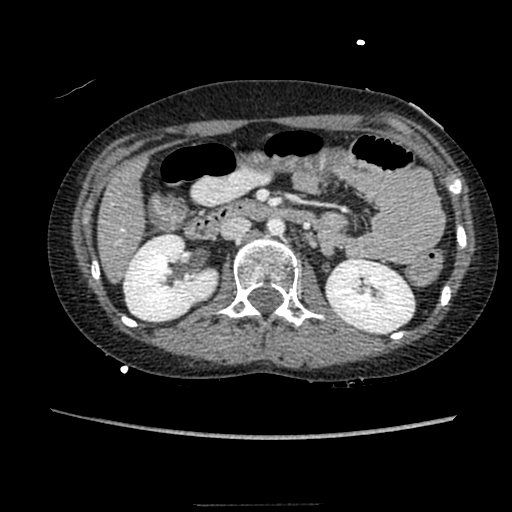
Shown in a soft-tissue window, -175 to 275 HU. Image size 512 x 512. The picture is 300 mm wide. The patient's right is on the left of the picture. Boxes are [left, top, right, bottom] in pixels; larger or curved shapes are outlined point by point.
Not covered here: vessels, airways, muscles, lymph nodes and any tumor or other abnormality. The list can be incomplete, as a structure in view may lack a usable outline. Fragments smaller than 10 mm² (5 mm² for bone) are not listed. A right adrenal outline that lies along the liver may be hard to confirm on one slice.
CT, axial slice, girl aged 12, with intravenous and oral contrast.
On this slice:
| Label | Position |
|---|---|
| Liver | outline 141,158 148,158 138,180 144,206 144,229 139,244 129,258 120,279 113,283 104,271 98,251 99,209 113,176 |
| Right kidney | outline 165,234 179,236 185,243 185,252 189,257 213,269 217,280 212,293 185,313 167,321 147,322 134,316 128,309 123,295 124,277 138,249 148,240 |
| Large bowel | [147, 192, 186, 232]; [237, 147, 346, 173]; [405, 248, 443, 286] |
| Small bowel | outline 204,141 227,144 234,151 238,165 260,172 272,172 270,182 266,186 260,186 215,206 195,204 189,196 189,188 193,182 167,185 159,177 158,164 169,150; [263, 128, 323, 156]; [291, 173, 325, 195]; outline 363,133 389,138 404,145 413,152 417,166 431,171 445,215 444,230 434,246 407,263 349,257 344,247 335,247 331,256 326,257 320,248 316,227 321,216 330,210 346,218 352,238 372,232 370,221 379,210 333,174 346,162 353,140 |
| Duodenum | outline 241,199 251,199 257,203 273,208 312,212 316,216 315,224 295,222 278,217 257,220 244,215 232,215 222,223 215,236 211,239 191,239 184,235 185,226 195,216 |
| Vertebral canal | [250, 288, 280, 311] |
| Left kidney | outline 349,259 381,264 405,281 415,301 413,313 405,323 387,332 375,333 355,327 334,311 326,296 326,282 334,268 |
| Bone | [92, 264, 99, 277]; [123, 317, 134, 325]; outline 255,240 278,242 292,253 298,265 297,299 306,310 319,317 307,317 299,324 286,319 276,312 284,300 281,292 274,287 264,286 255,287 247,296 256,310 253,315 232,316 223,312 233,302 237,293 234,273 236,256 243,247; [393, 333, 401, 338]; [442, 287, 449, 304]; [450, 181, 460, 193]; [458, 228, 465, 245] |
| Body surface (skin) | outline 226,80 306,80 383,92 426,112 457,143 475,167 489,197 497,227 499,258 495,282 481,314 454,345 432,361 406,373 348,383 305,381 264,372 223,379 177,379 125,366 99,349 72,322 54,288 46,246 52,205 68,169 86,146 119,118 171,94 |